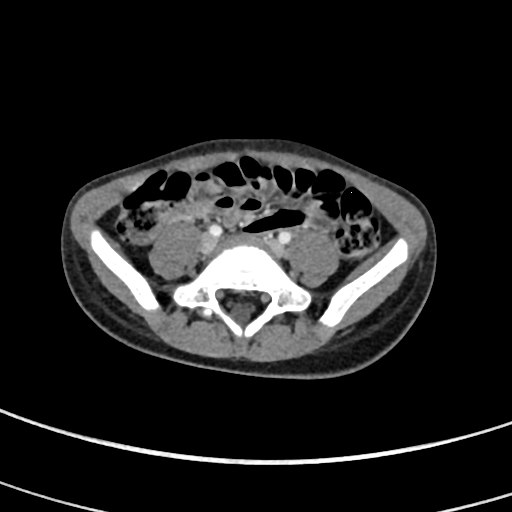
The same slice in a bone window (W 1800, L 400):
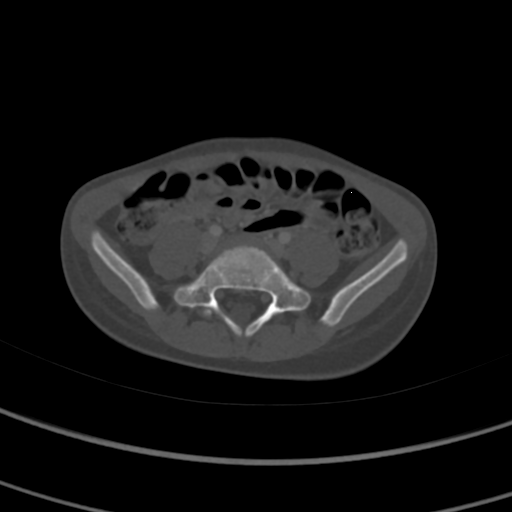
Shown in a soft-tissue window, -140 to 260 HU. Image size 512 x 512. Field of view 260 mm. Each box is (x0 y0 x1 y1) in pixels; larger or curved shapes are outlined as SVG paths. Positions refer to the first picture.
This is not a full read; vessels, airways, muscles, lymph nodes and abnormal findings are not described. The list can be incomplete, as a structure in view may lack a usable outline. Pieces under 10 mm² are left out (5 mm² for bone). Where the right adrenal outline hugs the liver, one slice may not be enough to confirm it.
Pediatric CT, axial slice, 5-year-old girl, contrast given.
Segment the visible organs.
| Structure | Location |
|---|---|
| Large bowel | outline M163 169L181 170L191 176L192 190L188 198L167 214L162 228L150 245L142 247L124 242L116 233L114 226L122 201L146 177Z; outline M350 186L361 191L375 208L380 223V241L371 253L358 259L345 260L340 258L336 251L332 240V232L340 221V200L346 188Z |
| Small bowel | outline M241 155L271 163L324 167L341 174L346 184L338 200L337 223L330 230L309 224L265 234L242 231L248 223L274 211L279 205L277 199L269 201L258 211L247 213L228 228L216 216H202L195 222L166 223L169 214L191 197L194 172Z |
| Bone | outline M94 231H97L109 246L145 280L157 302L156 308H144L138 302L128 286L104 263L94 251L91 245V235Z; outline M235 247L264 251L292 282L309 294L306 307L298 311L277 313L250 336H246L245 329L272 301L266 291L230 287H221L215 291L220 310L241 329L240 335L213 310L205 314V308L201 305L189 307L180 305L175 300L174 294L179 287L193 282L215 258Z; outline M400 239L407 245V256L405 260L359 295L336 324L329 326L323 323L320 319L328 308L333 296L344 286L371 269Z |
| Body surface (skin) | outline M218 138H280L308 144L403 187L423 204L435 231L433 282L417 318L383 357L359 371L328 379L297 380L227 373L169 361L132 349L101 330L81 309L66 281L61 256L64 215L76 192L88 182L110 172L190 144Z |